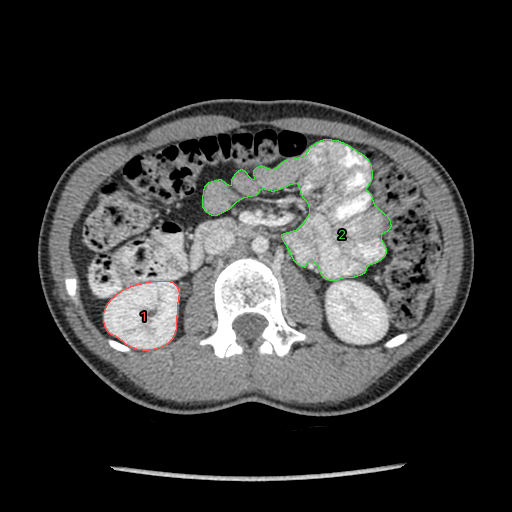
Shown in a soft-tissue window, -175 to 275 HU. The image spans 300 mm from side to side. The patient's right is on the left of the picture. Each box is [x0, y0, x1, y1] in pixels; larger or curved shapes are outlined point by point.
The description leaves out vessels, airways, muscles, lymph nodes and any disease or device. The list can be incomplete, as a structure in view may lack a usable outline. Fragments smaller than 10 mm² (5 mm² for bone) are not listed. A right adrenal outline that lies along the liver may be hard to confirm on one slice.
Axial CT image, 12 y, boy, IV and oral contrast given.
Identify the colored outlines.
1: right kidney
2: small bowel
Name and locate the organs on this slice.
Vertebral canal: [231, 312, 268, 339]. Duodenum at outline 224,217 229,217 253,230 256,233 256,236 254,238 249,238 236,235 230,229 220,226 213,228 208,232 203,240 204,259 202,264 193,273 190,273 188,268 188,257 194,240 196,228 207,221 216,220; area 4.0 cm². Small bowel at outline 323,139 343,142 368,159 372,178 366,189 391,224 381,235 385,255 370,264 364,273 337,280 323,277 312,261 305,267 296,263 281,237 281,234 295,230 309,213 308,204 296,183 274,191 263,188 217,215 209,214 202,207 203,189 208,182 221,179 230,185 232,177 240,169 253,179 256,167 261,165 273,169 284,160 304,155 311,145; area 44.1 cm². The large bowel is at outline 264,127 304,133 308,139 306,150 294,157 278,157 269,164 259,163 248,169 233,159 219,160 217,164 207,162 195,178 194,194 170,204 153,200 148,205 155,222 171,219 183,225 186,275 176,280 154,279 134,283 105,299 92,293 87,271 95,254 83,243 81,229 96,207 100,189 109,179 116,179 127,189 130,187 121,172 129,158 139,153 156,152 182,140; outline 363,147 384,160 396,163 408,178 419,185 419,197 427,200 437,224 442,248 434,283 421,319 412,328 395,326 387,312 390,295 384,275 393,258 387,243 392,221 374,199 371,187 375,172 369,157 361,151; area 79.2 cm². The right kidney is at outline 150,281 170,281 177,286 179,295 176,330 167,344 142,350 131,347 110,334 104,326 103,312 110,299 121,290; area 14.5 cm². Left kidney at outline 348,279 356,280 370,287 380,297 385,307 388,320 387,330 379,340 373,343 358,345 343,341 333,332 328,323 325,313 326,291 333,283; area 11.4 cm². The bone is at [66, 279, 76, 296]; [109, 340, 128, 351]; outline 250,258 269,268 280,281 278,283 283,294 280,302 284,321 305,338 293,341 282,356 273,348 271,353 261,353 260,347 265,341 262,334 268,321 260,313 244,312 237,315 231,323 236,336 235,342 242,351 221,358 215,354 211,344 200,343 217,329 214,284 220,273 231,263; [386, 334, 406, 347]. Body surface (skin) at outline 221,98 306,100 363,116 403,134 427,150 448,173 461,196 473,239 473,272 463,309 446,337 421,365 393,392 369,407 331,417 300,415 261,403 242,403 189,415 157,411 131,401 106,384 74,351 52,317 40,282 38,240 48,200 65,169 82,153 108,138 176,108.